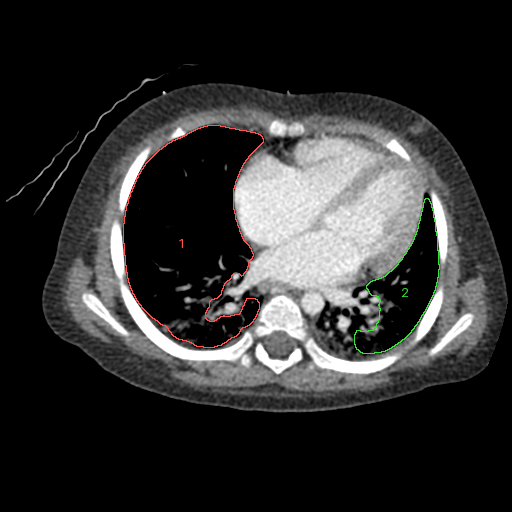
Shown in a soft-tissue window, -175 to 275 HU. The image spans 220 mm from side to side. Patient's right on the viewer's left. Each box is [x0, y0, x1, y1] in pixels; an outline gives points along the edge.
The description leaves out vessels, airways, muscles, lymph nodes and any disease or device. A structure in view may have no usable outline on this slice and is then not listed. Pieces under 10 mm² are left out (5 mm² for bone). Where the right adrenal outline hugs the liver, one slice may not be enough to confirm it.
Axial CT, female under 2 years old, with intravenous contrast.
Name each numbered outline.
1: right lung
2: left lung
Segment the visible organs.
Spinal canal: [267, 332, 291, 356]. Right lung: outline 207,125 255,132 263,138 243,164 233,189 235,218 253,256 243,275 234,273 224,284 221,294 209,302 205,317 213,321 223,315 238,314 246,298 257,299 259,309 253,321 236,336 214,347 196,346 176,338 141,307 128,282 123,243 126,205 145,163 167,143. Left lung at outline 425,198 431,203 437,235 439,269 433,295 419,321 404,339 385,351 362,353 355,347 354,334 356,330 372,330 378,321 380,309 380,300 369,293 366,285 384,276 402,258 416,233. Heart: outline 324,137 372,140 401,158 423,186 423,199 409,246 389,271 366,282 324,287 278,275 256,258 238,221 236,183 244,162 255,151 276,142. The esophagus is at [258, 282, 296, 293]. The nipple region of the left breast is at [405, 112, 436, 136]. The skeleton is at outline 84,294 90,294 94,296 107,310 110,316 127,333 123,334 118,331 91,309 83,299; [110, 223, 123, 279]; outline 146,149 148,149 147,155 135,177 122,210 120,209 119,198 124,178 136,158; outline 121,281 151,323 168,339 183,348 195,351 219,350 237,343 247,332 251,337 251,342 238,357 229,360 192,360 172,355 153,342 132,317 122,296; [256, 296, 304, 339]; [256, 344, 301, 373]; [269, 120, 304, 135]; outline 309,340 312,340 318,348 328,355 350,362 379,360 388,356 396,356 396,358 387,366 376,371 368,373 341,372 334,369 319,366 314,361 314,358 306,346; [386, 140, 409, 160]; [416, 290, 442, 340]; outline 466,314 470,314 472,316 471,322 467,327 453,337 442,348 434,353 431,353 431,351 452,327; outline 432,194 434,194 438,199 442,207 446,222 447,251 445,258 443,260 440,256 438,231 432,202. The outer skin contour is at outline 198,83 232,83 284,92 350,91 371,94 416,111 445,136 477,192 510,287 510,300 495,344 478,372 453,383 354,407 293,413 250,411 191,403 137,387 104,369 54,331 44,312 44,287 68,206 90,158 115,125 137,106 168,90.